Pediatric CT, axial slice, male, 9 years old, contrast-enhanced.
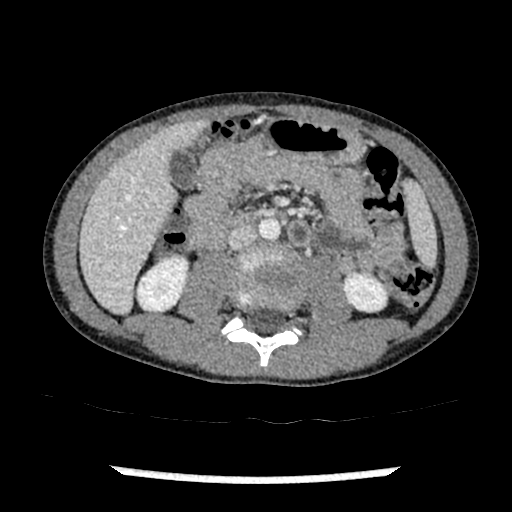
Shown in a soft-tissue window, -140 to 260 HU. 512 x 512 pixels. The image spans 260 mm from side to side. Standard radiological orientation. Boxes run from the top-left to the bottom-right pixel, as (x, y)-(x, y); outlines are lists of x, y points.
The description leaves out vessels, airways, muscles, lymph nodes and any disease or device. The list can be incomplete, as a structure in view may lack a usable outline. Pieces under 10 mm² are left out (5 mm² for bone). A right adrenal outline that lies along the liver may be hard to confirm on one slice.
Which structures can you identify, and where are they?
Liver at outline (192, 120) (207, 122) (190, 144) (173, 147) (165, 159) (167, 179) (176, 191) (177, 199) (137, 273) (130, 311) (124, 315) (112, 313) (94, 298) (80, 266) (80, 229) (88, 203) (104, 175) (123, 155) (159, 131). Gallbladder at outline (175, 148) (181, 148) (185, 150) (193, 157) (195, 161) (197, 167) (197, 178) (193, 186) (189, 189) (183, 189) (177, 186) (168, 175) (167, 159) (170, 152). Spleen at outline (406, 178) (415, 181) (420, 186) (427, 200) (433, 219) (436, 240) (436, 257) (434, 265) (430, 268) (420, 259) (412, 242) (408, 219) (408, 201) (404, 186) (404, 180). Stomach: outline (274, 118) (304, 120) (351, 130) (361, 137) (365, 144) (365, 151) (357, 160) (342, 164) (291, 160) (281, 154) (266, 135) (265, 126). Duodenum: outline (237, 216) (249, 216) (254, 218) (255, 220) (252, 223) (248, 224) (233, 225) (227, 232) (226, 247) (223, 249) (220, 244) (221, 228) (229, 219). Small bowel: outline (260, 133) (279, 155) (290, 162) (355, 170) (364, 180) (360, 198) (362, 221) (374, 234) (381, 224) (401, 222) (406, 242) (403, 256) (377, 265) (370, 273) (343, 273) (333, 253) (322, 252) (311, 244) (296, 246) (288, 236) (289, 223) (305, 220) (315, 228) (327, 211) (316, 193) (285, 179) (263, 188) (243, 184) (228, 204) (231, 214) (219, 228) (217, 247) (192, 249) (187, 240) (189, 218) (183, 198) (202, 191) (199, 183) (202, 154) (209, 148) (231, 146). Large bowel: outline (178, 202) (181, 203) (182, 211) (186, 217) (185, 240) (189, 250) (184, 255) (171, 254) (156, 260) (154, 258) (154, 251) (157, 240) (170, 214); outline (236, 118) (250, 119) (254, 125) (253, 128) (247, 133) (241, 134) (232, 143) (229, 144) (217, 146) (208, 143) (202, 148) (198, 145) (197, 141) (200, 134) (210, 122); outline (378, 144) (390, 149) (399, 160) (399, 182) (405, 199) (405, 210) (399, 217) (369, 224) (362, 217) (362, 200) (368, 182) (365, 158) (368, 151); outline (392, 261) (410, 261) (419, 264) (434, 273) (435, 282) (433, 289) (427, 300) (418, 308) (412, 309) (403, 305) (396, 298) (384, 280) (381, 269) (388, 262). Right kidney at outline (171, 256) (182, 256) (188, 263) (182, 291) (176, 303) (169, 309) (162, 312) (148, 311) (142, 308) (138, 303) (136, 297) (137, 284) (150, 267). The left kidney is at outline (353, 273) (367, 274) (372, 276) (382, 284) (387, 293) (387, 302) (382, 309) (376, 312) (367, 312) (357, 309) (351, 304) (345, 292) (344, 280) (348, 275). Bone at outline (236, 317) (241, 320) (243, 328) (261, 338) (270, 338) (277, 333) (281, 333) (286, 330) (292, 331) (294, 328) (299, 330) (301, 333) (296, 335) (298, 340) (294, 344) (284, 344) (274, 348) (270, 353) (267, 364) (265, 366) (262, 366) (260, 365) (260, 355) (251, 344) (247, 342) (233, 342) (228, 339) (226, 334) (222, 333) (222, 329); (240, 295)-(248, 301). The body surface (skin) is at outline (243, 91) (301, 94) (373, 112) (417, 137) (449, 171) (473, 218) (478, 242) (478, 269) (473, 291) (459, 317) (425, 348) (381, 372) (325, 385) (218, 383) (167, 371) (105, 349) (78, 332) (59, 311) (45, 277) (44, 236) (56, 197) (80, 161) (109, 134) (145, 114) (192, 98).